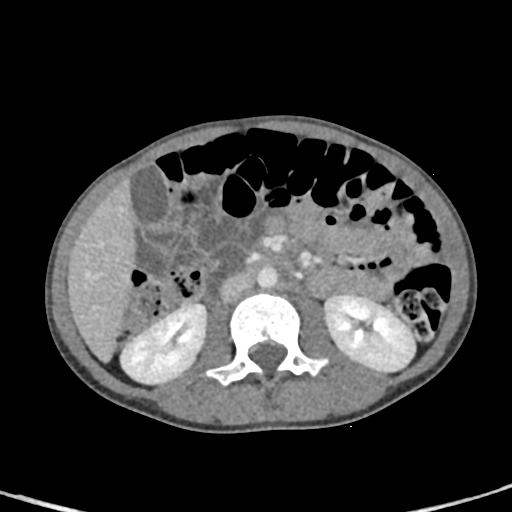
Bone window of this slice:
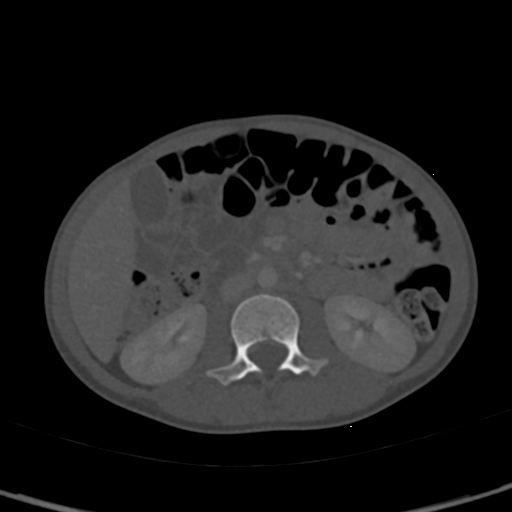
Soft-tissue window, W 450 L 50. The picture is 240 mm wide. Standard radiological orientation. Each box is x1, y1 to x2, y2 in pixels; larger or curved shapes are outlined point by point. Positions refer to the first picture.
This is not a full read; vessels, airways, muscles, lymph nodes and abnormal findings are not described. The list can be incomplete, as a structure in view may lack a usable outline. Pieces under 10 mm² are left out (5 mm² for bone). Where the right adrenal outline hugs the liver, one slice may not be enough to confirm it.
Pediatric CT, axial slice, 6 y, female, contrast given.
Outlined structures:
| Organ or tissue | Where |
|---|---|
| Liver | outline [123, 180, 132, 232, 132, 257, 117, 338, 111, 357, 105, 363, 89, 349, 73, 320, 66, 277, 82, 226]; about 17.7 cm² on this slice |
| Gallbladder | x1=128 y1=163 x2=171 y2=225; about 4.8 cm² on this slice |
| Duodenum | outline [273, 254, 288, 258, 292, 263, 291, 269, 286, 270, 276, 265, 266, 264, 263, 265, 254, 275, 251, 275, 246, 271, 245, 267, 248, 263]; about 1.2 cm² on this slice |
| Small intestine | outline [238, 128, 243, 130, 248, 153, 262, 162, 275, 184, 293, 197, 307, 196, 321, 209, 338, 208, 346, 183, 368, 172, 378, 161, 415, 190, 398, 205, 406, 218, 414, 246, 437, 258, 414, 262, 398, 273, 391, 281, 387, 304, 348, 291, 332, 293, 323, 299, 314, 297, 296, 283, 296, 280, 304, 279, 303, 273, 288, 256, 278, 253, 288, 238, 285, 234, 265, 236, 261, 246, 246, 259, 243, 267, 225, 279, 211, 298, 207, 297, 208, 269, 201, 260, 180, 260, 162, 274, 133, 263, 134, 223, 154, 227, 172, 213, 170, 188, 154, 159, 176, 148]; about 61.2 cm² on this slice |
| Large intestine | outline [183, 261, 199, 261, 205, 265, 207, 286, 203, 295, 197, 300, 184, 303, 159, 316, 133, 334, 115, 353, 132, 267, 136, 266, 162, 276]; outline [249, 126, 267, 127, 353, 146, 372, 154, 375, 161, 366, 172, 343, 185, 338, 206, 322, 208, 313, 203, 308, 195, 295, 196, 270, 177, 263, 161, 251, 155, 247, 147, 244, 132]; outline [427, 261, 442, 261, 451, 266, 453, 291, 449, 308, 435, 337, 430, 341, 421, 342, 394, 309, 392, 284, 394, 279, 409, 267]; outline [414, 194, 418, 194, 421, 197, 435, 218, 443, 243, 443, 251, 440, 254, 430, 254, 424, 252, 420, 250, 414, 243, 408, 218, 400, 206, 400, 203, 405, 198]; about 34.3 cm² on this slice |
| Right kidney | outline [193, 303, 202, 303, 205, 306, 207, 321, 204, 343, 192, 366, 174, 379, 160, 384, 145, 384, 128, 376, 119, 362, 119, 354, 125, 344, 164, 316]; about 10.5 cm² on this slice |
| Left kidney | outline [338, 294, 363, 296, 399, 318, 415, 341, 416, 351, 411, 361, 398, 371, 383, 372, 362, 365, 345, 355, 330, 336, 323, 308, 327, 298]; about 11.3 cm² on this slice |
| Skeleton | outline [258, 294, 283, 298, 295, 310, 299, 319, 297, 344, 300, 351, 312, 360, 327, 360, 314, 375, 307, 370, 300, 374, 288, 369, 279, 370, 288, 350, 268, 335, 267, 339, 256, 342, 247, 351, 247, 356, 261, 372, 248, 372, 242, 378, 225, 385, 217, 378, 207, 375, 208, 370, 226, 366, 234, 360, 236, 344, 231, 335, 232, 316, 242, 301] |
| Outer skin contour | outline [279, 116, 301, 116, 330, 122, 383, 144, 412, 161, 443, 191, 463, 223, 475, 261, 475, 308, 460, 346, 435, 376, 406, 396, 366, 417, 330, 427, 241, 433, 200, 432, 158, 421, 103, 397, 86, 385, 66, 363, 54, 342, 46, 315, 48, 260, 68, 211, 103, 172, 170, 134, 210, 122] |